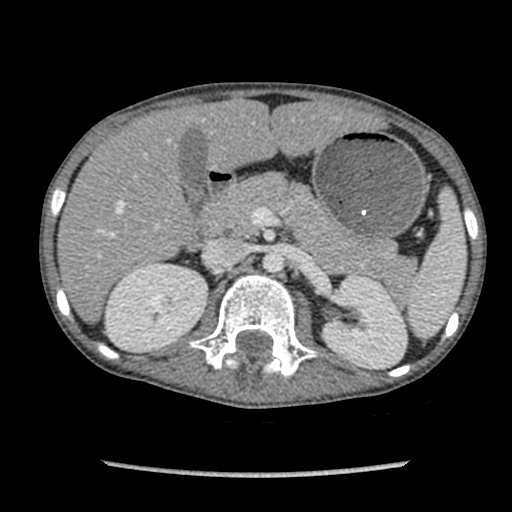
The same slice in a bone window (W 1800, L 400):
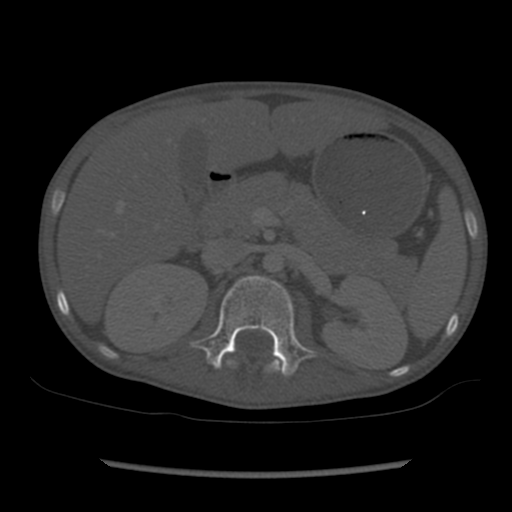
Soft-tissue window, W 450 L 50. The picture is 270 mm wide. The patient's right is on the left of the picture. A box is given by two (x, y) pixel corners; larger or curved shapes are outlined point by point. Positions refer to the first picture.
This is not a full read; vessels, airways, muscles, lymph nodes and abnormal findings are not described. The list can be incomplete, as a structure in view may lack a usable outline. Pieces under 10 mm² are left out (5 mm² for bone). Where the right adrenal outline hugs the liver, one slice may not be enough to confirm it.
Transverse CT slice, male aged 12, IV contrast given.
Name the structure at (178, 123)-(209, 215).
Gallbladder.
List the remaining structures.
Liver: outline (230, 99) (256, 100) (269, 109) (293, 102) (328, 102) (377, 116) (387, 126) (340, 131) (304, 155) (287, 156) (280, 149) (272, 157) (233, 168) (210, 164) (212, 152) (207, 129) (198, 121) (189, 122) (180, 132) (175, 155) (179, 197) (194, 222) (184, 245) (171, 257) (142, 263) (122, 273) (109, 288) (98, 321) (84, 321) (68, 300) (57, 258) (60, 218) (82, 167) (110, 135) (142, 114)
Right kidney: outline (155, 263) (181, 266) (201, 275) (207, 285) (205, 305) (193, 327) (168, 345) (148, 352) (126, 351) (116, 346) (107, 334) (104, 323) (106, 304) (114, 286) (124, 275) (140, 266)
Duodenum: (188, 219)-(208, 250); (207, 168)-(236, 196)
Pancreas: outline (266, 172) (275, 172) (307, 187) (324, 213) (349, 236) (363, 241) (393, 241) (400, 255) (414, 258) (417, 264) (405, 308) (399, 308) (379, 279) (361, 273) (337, 274) (322, 267) (295, 237) (286, 219) (268, 207) (258, 205) (249, 211) (249, 219) (258, 228) (251, 238) (213, 234) (209, 221) (202, 214) (205, 204) (240, 182)
Spinal canal: (239, 331)-(269, 356)
Stomach: outline (356, 130) (378, 130) (399, 138) (410, 147) (423, 168) (426, 191) (422, 208) (413, 223) (394, 237) (365, 239) (347, 232) (326, 213) (317, 197) (313, 164) (318, 150) (330, 139)
Left kidney: outline (355, 275) (377, 281) (388, 293) (405, 322) (405, 353) (391, 367) (369, 369) (351, 363) (333, 352) (322, 337) (322, 328) (328, 322) (340, 320) (350, 327) (357, 322) (358, 318) (350, 306) (337, 296) (342, 281)
Spleen: outline (444, 184) (453, 190) (461, 215) (467, 251) (465, 277) (460, 296) (447, 320) (435, 334) (421, 340) (409, 328) (407, 301) (412, 281) (439, 228) (437, 202)
Skeleton: (51, 190)-(64, 214); (57, 290)-(69, 315); (99, 345)-(117, 358); outline (253, 275) (274, 280) (284, 288) (293, 309) (295, 337) (315, 354) (301, 360) (289, 375) (279, 370) (266, 369) (275, 358) (272, 354) (273, 339) (259, 328) (239, 331) (235, 337) (235, 351) (223, 355) (219, 368) (208, 362) (203, 349) (190, 344) (214, 332) (227, 292) (241, 278); (389, 366)-(409, 376); (446, 313)-(458, 336); (465, 210)-(477, 238)
Outer skin contour: outline (216, 82) (295, 82) (353, 90) (383, 100) (418, 118) (454, 149) (481, 207) (486, 231) (485, 272) (477, 304) (466, 328) (450, 351) (423, 376) (373, 396) (313, 405) (246, 409) (110, 373) (85, 357) (65, 335) (48, 304) (39, 262) (42, 207) (55, 172) (77, 141) (113, 112) (158, 94)